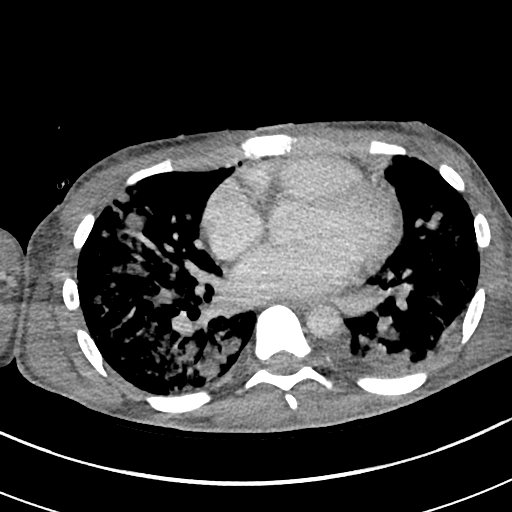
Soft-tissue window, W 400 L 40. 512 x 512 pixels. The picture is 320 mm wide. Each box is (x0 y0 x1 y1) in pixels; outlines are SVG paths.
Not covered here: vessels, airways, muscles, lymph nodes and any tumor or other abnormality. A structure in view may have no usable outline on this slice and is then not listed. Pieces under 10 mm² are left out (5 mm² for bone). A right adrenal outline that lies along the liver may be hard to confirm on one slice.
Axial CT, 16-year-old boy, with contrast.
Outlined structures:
- Right lung: outline M220 168L232 171L208 196L193 240V245L206 253L220 272L203 269L187 258L182 260L183 268L195 279L193 293L199 299V315L191 319L184 309H180L170 319L171 329L178 337L172 340L167 333L157 340L151 354L157 364L165 361L162 377L167 381L183 374L185 379L166 393H153L128 381L113 368L90 333L78 293L80 252L94 223L109 207L122 224L116 230L117 239L130 250L131 256L113 270L145 277L148 272L143 265L142 251L148 249L171 266L170 275L173 277L180 266L143 233L146 218L134 209L125 213L115 202H128L127 189L156 174L210 172Z with a hole M165 242L174 248L172 253L164 250Z with a hole M160 286L173 288L181 297L172 304L158 306L143 297L157 293Z with a hole M133 307L136 309L134 314L123 322L122 318Z with a hole M153 321L157 325L152 340L136 334Z; outline M249 312L254 314L255 322L253 325L251 335L244 345L242 344V340L236 335L228 337L226 336L225 330H211V328L208 325V323L211 320L220 316L229 319L239 314Z; (229 355 236 362)
- Heart: outline M298 156L350 160L376 172L395 195L401 216V233L388 256L353 287L309 297L256 295L237 286L221 269L204 239L203 215L212 194L240 168L264 160Z
- Esophagus: (264 298 297 307)
- Spinal canal: (271 351 294 373)
- Left lung: outline M399 155L417 158L431 166L463 197L473 217L479 254V274L473 295L443 330L434 346L415 361L406 349L389 352L376 338L360 337L361 347L354 350L346 324L351 318L374 311L389 297L401 309L407 306L406 299L411 289L408 284L384 289L370 281L380 272L403 234L400 203L395 189L385 177L392 159Z with a hole M434 214H438L440 219L431 229L426 223Z with a hole M386 271L394 274L391 280L383 275Z with a hole M381 316L392 319L393 333L387 337L377 335L376 325Z
- Skeleton: (62 279 78 309); outline M88 214H90L93 217V224L84 242L78 248L74 245V234L80 223Z; outline M78 330L84 331L93 341L101 356L102 367L105 372V375L101 374L92 365L82 351L77 338Z; outline M166 161H169V164L171 166L170 170L152 173L132 183H128V179L136 172L150 168Z; (147 392 209 412); (242 135 291 157); outline M305 366L310 367L323 377L326 381L329 382L331 385L330 387L309 377L296 382L288 390H284L276 385L263 381L246 387L247 382L258 371L262 369L273 375L287 376L296 373Z; (256 305 310 360); (285 394 296 408); (358 373 425 395); (370 141 404 154); outline M442 165L450 167L461 178L463 182V189H457L442 176L440 173V168Z; outline M480 289L484 291V305L480 318L471 335L464 342H462L463 322L466 312L472 299Z; (474 214 490 247)
- Outer skin contour: outline M323 120L422 122L451 138L474 160L511 215L509 359L425 399L382 415L332 427L263 434L194 433L117 419L35 386L14 367L1 366V230L18 240L27 239L73 182L98 161L122 148L181 134Z